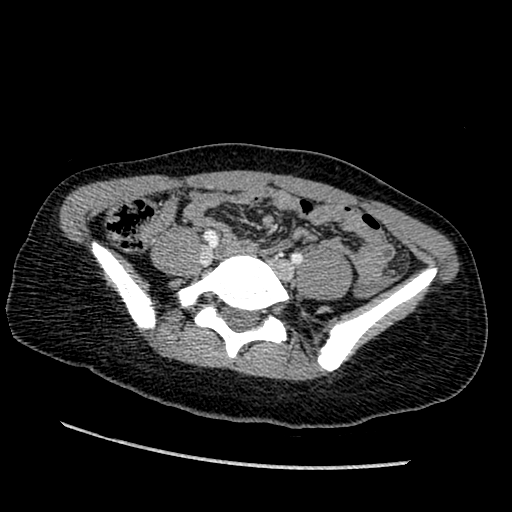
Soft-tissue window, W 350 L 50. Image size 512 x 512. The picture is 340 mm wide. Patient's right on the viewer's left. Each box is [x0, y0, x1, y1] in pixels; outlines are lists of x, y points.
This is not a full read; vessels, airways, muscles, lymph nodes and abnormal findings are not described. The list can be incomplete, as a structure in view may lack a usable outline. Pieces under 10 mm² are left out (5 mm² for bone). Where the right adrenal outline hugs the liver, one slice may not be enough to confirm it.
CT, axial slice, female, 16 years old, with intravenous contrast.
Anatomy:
[{"structure": "large intestine", "location": ["outline 138,196 154,201 159,208 160,217 155,226 147,232 150,246 145,253 122,253 114,249 104,237 103,217 106,210 111,206", "outline 299,226 303,226 320,238 338,238 343,245 353,251 360,252 372,263 379,267 381,270 380,274 377,276 371,276 358,273 355,270 351,260 346,254 320,241 295,241 293,239 293,234 296,228"], "area": "16.1 cm²"},
{"structure": "small intestine", "location": ["outline 170,196 175,196 177,198 177,204 173,221 169,228 163,233 156,237 150,238 149,232 155,228 162,215 160,203", "outline 261,185 273,186 317,204 345,204 368,212 381,225 389,244 395,250 394,257 380,266 359,248 365,240 356,232 339,227 339,221 313,225 298,216 295,210 279,207 271,197 252,203 224,201 208,208 203,214 227,225 236,241 252,240 260,250 271,248 285,238 290,239 291,244 266,254 237,253 218,257 216,251 223,234 212,227 195,225 185,217 182,209 191,199 189,193 239,193"], "area": "27.9 cm²"},
{"structure": "bones", "location": ["outline 94,243 104,248 117,260 149,299 149,305 153,310 155,320 151,327 140,327 134,320 120,294 118,287 107,274 94,254 92,247", "outline 238,255 254,257 267,264 285,290 287,299 250,310 232,306 216,293 208,290 198,294 191,304 187,306 182,304 179,294 182,289 203,279 225,260", "outline 207,307 212,307 216,312 216,316 222,319 232,331 237,333 257,330 271,316 281,322 285,330 286,338 279,343 263,339 246,342 238,349 234,357 230,357 227,354 226,344 223,337 214,329 200,326 195,321 196,316", "outline 432,268 436,271 430,282 415,295 385,313 370,326 336,368 328,370 321,366 318,362 318,357 322,353 321,350 329,339 330,332 334,326 369,311 420,274"]},
{"structure": "skin surface", "location": ["outline 224,142 309,150 339,158 428,206 456,228 473,255 487,314 487,339 481,363 457,394 423,409 386,415 341,429 293,430 265,424 239,424 207,419 155,403 85,369 38,353 16,338 7,309 14,262 38,210 63,180 93,166"]}]